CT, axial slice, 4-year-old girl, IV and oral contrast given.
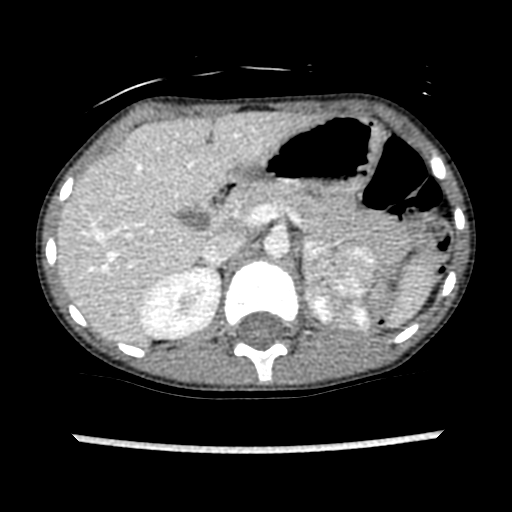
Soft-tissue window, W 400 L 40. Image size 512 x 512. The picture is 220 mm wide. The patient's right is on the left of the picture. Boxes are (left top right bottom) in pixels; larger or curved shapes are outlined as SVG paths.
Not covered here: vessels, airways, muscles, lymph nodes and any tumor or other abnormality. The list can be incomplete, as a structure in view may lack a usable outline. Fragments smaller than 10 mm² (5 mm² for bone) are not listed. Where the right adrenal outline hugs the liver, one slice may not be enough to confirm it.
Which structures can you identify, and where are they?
Vertebral canal: (241 312 279 349)
Liver: outline M240 112L311 113L315 120L295 131L259 160L241 167L205 201L187 205L181 210L179 218L186 227L209 233L211 238L194 265L161 277L147 290L141 322L149 339L142 345L113 339L79 310L60 275L58 234L62 214L71 195L91 166L143 126Z; area 51.2 cm²
Gallbladder: (181 206 210 230)
Spleen: (389 265 431 327); area 3.0 cm²
Stomach: outline M349 112L372 115L382 127L375 158L361 184L353 188H326L280 181L266 175L264 167L267 160L287 140L326 118Z; area 12.0 cm²
Pancreas: outline M262 184L289 186L311 194L321 208L326 234L321 239H314L310 235L302 216L291 206L278 201L264 203L258 206L248 217H240L242 198L247 188L251 185Z; area 4.0 cm²
Duodenum: outline M233 177H240L245 179L247 181V185L234 207L225 218L218 223L209 211L210 201L214 194Z; area 1.9 cm²
Small bowel: outline M339 228L351 229L391 262L379 307L370 318L369 333L364 337L328 328L316 318L306 300L303 239L321 241Z; area 13.1 cm²
Large bowel: outline M388 131L402 135L423 154L449 200L454 222L453 254L440 281H434L433 270L427 264L411 267L397 264L368 241L359 224L361 193Z; (370 314 386 333); area 18.1 cm²
Right kidney: outline M199 266L214 268L220 278V296L211 319L203 327L182 337L163 339L153 337L143 318L149 290L162 278Z; area 8.0 cm²
Bone: (46 238 56 264); (59 178 72 200); (69 305 86 325); (118 343 143 357); outline M255 261L277 266L291 278L297 297V312L291 320H285L267 310H257L242 316L233 324L228 321L224 308L226 293L232 279L244 266Z; outline M240 343H243L259 351H265L274 344L279 343L283 345L287 351L285 354H280L273 359L271 365L270 379L261 380L259 378L255 364L252 360L246 355L238 356L234 353L236 346Z; (394 324 417 342); (431 157 445 178); (442 272 455 295); (455 208 464 229)
Body surface (skin): outline M325 93L372 94L406 109L449 155L467 191L475 227L471 273L454 311L416 353L384 373L320 389L192 391L161 385L120 371L91 354L66 330L51 309L40 283L35 254L36 229L42 204L54 179L99 126L124 106L155 95L245 98Z